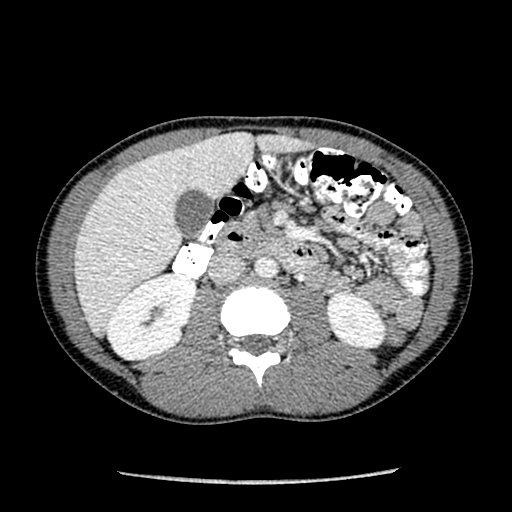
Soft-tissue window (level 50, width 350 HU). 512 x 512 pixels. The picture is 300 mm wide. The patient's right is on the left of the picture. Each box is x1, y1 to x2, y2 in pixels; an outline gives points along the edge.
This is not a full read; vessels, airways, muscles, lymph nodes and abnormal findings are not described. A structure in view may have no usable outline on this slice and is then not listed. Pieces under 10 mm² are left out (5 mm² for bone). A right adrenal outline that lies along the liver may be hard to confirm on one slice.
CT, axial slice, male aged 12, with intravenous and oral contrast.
Anatomy:
- Spinal canal: x1=244 y1=334 x2=269 y2=354
- Liver: outline [235, 132, 249, 132, 255, 136, 283, 135, 316, 145, 301, 151, 270, 152, 262, 150, 256, 143, 241, 174, 217, 197, 213, 198, 200, 187, 190, 186, 182, 190, 173, 203, 173, 218, 182, 238, 171, 260, 159, 273, 135, 285, 119, 300, 106, 321, 102, 337, 97, 338, 82, 312, 73, 268, 78, 234, 97, 195, 119, 172, 143, 158]
- Gallbladder: x1=174 y1=189 x2=213 y2=237
- Duodenum: outline [231, 221, 242, 221, 258, 230, 279, 231, 288, 242, 317, 244, 325, 252, 325, 259, 321, 264, 308, 271, 291, 273, 269, 254, 245, 258, 220, 251, 216, 248, 218, 233, 224, 225]
- Small intestine: outline [380, 200, 392, 206, 395, 220, 415, 210, 425, 228, 428, 285, 421, 297, 423, 310, 419, 323, 413, 329, 405, 328, 395, 315, 384, 314, 358, 293, 341, 291, 325, 294, 308, 288, 304, 283, 307, 275, 326, 264, 351, 270, 362, 281, 390, 269, 387, 258, 379, 250, 333, 228, 321, 215, 324, 207, 337, 205, 350, 217, 363, 220, 370, 207]
- Large intestine: outline [261, 153, 274, 154, 277, 157, 277, 163, 267, 173, 261, 195, 244, 209, 240, 217, 229, 221, 220, 229, 203, 274, 194, 277, 173, 272, 172, 264, 181, 245, 186, 241, 193, 241, 204, 231, 211, 220, 218, 200, 244, 176, 251, 160]; outline [318, 147, 344, 151, 388, 174, 408, 194, 411, 200, 409, 209, 400, 216, 388, 201, 379, 197, 362, 215, 353, 216, 344, 210, 341, 203, 318, 203, 310, 186, 307, 183, 301, 185, 294, 174, 297, 158, 308, 156]; x1=385 y1=317 x2=405 y2=346
- Right kidney: outline [169, 274, 185, 275, 197, 286, 188, 318, 180, 330, 181, 337, 174, 346, 153, 357, 141, 360, 121, 357, 112, 348, 106, 334, 110, 318, 120, 303, 137, 287, 152, 278]
- Left kidney: x1=327 y1=293 x2=385 y2=348
- Bones: outline [249, 287, 267, 288, 281, 299, 289, 314, 289, 320, 281, 331, 274, 335, 263, 333, 233, 335, 225, 327, 220, 314, 226, 299, 233, 292]; outline [233, 349, 247, 352, 254, 356, 258, 356, 266, 352, 272, 352, 277, 354, 279, 360, 277, 363, 270, 365, 266, 368, 261, 378, 261, 381, 258, 382, 254, 373, 248, 366, 242, 363, 236, 363, 234, 361, 231, 354]
- Skin surface: outline [191, 116, 314, 116, 339, 120, 393, 142, 435, 173, 452, 195, 465, 222, 471, 244, 473, 273, 467, 307, 456, 331, 421, 372, 378, 404, 341, 419, 321, 422, 251, 419, 219, 425, 185, 425, 159, 419, 128, 405, 95, 382, 68, 356, 46, 322, 36, 287, 36, 249, 52, 203, 69, 179, 108, 147, 149, 126]